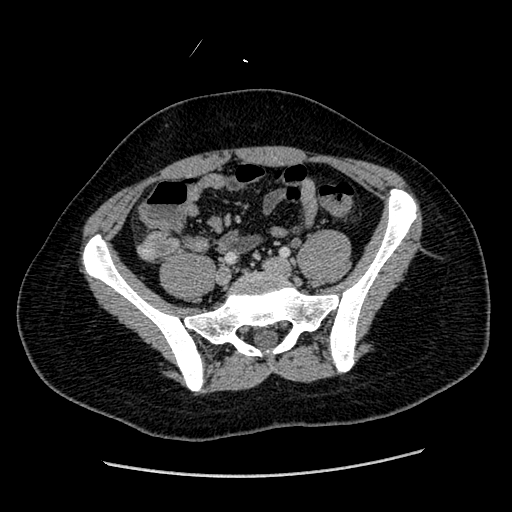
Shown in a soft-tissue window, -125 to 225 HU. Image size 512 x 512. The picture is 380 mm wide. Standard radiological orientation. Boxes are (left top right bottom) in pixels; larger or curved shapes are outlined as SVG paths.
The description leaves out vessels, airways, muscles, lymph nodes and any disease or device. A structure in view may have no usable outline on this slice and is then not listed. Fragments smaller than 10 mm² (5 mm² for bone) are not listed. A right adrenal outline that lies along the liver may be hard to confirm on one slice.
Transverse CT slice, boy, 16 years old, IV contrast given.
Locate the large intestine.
Outline M163 179L193 180L194 195L191 209L181 233H174L169 229H151L140 218L139 209L142 202L152 187Z; outline M321 170L346 178L356 189L353 208L345 220L334 216L319 200L314 215L307 221L299 220L306 209L307 200L304 197L291 196L280 209L278 197L282 191L292 188L295 183L301 182L309 175Z.
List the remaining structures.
- Small intestine: outline M241 162L258 164L271 168H281L297 162L303 164L295 170L289 181L279 190L273 201V208L270 212L266 213L263 205L264 200L278 188L276 182L271 179L262 178L232 191H228L222 187H208L203 190L200 188V177L203 174H226L236 164Z
- Skeleton: outline M96 235L100 236L105 243L112 263L124 281L153 308L176 317L192 339L201 361L202 382L198 390H192L187 385L176 357L158 326L127 298L87 272L83 258L84 249Z; outline M393 189L405 192L413 200L416 215L366 292L357 317L353 363L349 369L340 371L332 356L330 336L338 304L315 329L302 331L289 349L279 353L273 351L293 327L287 319L238 327L235 335L261 354L249 356L231 342L213 343L186 326V317L213 312L231 295H263L293 288L308 296L335 295L339 303L343 293L367 271L382 244Z
- Outer skin contour: outline M253 88L292 92L335 110L415 159L446 187L471 222L483 253L491 303L487 350L478 366L458 383L411 409L382 419L348 425L278 427L203 442L151 437L69 401L38 376L26 356L18 332L16 307L20 287L32 260L65 208L135 127L159 110L188 98Z